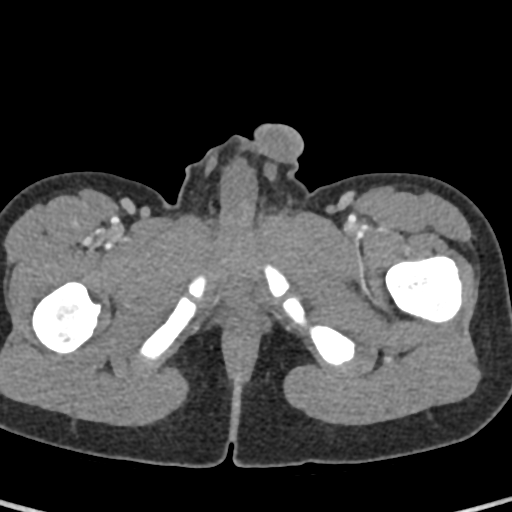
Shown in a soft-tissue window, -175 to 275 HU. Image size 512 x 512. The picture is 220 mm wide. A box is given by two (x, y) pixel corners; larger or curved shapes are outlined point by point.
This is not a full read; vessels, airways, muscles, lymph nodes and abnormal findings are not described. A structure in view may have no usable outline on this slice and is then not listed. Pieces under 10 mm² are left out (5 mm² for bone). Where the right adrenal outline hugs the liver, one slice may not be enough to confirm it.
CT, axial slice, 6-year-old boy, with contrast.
Structures:
[{"structure": "right proximal femur", "location": ["outline (73, 282) (84, 287) (90, 301) (97, 304) (99, 310) (91, 335) (69, 351) (58, 351) (47, 346) (40, 339) (34, 327) (33, 315) (36, 307) (48, 295)"]},
{"structure": "left proximal femur", "location": ["outline (435, 257) (453, 261) (461, 284) (458, 308) (450, 318) (444, 321) (433, 321) (402, 309) (386, 283) (386, 274) (393, 266)"]},
{"structure": "other bones", "location": ["outline (183, 297) (187, 298) (195, 305) (193, 315) (173, 341) (158, 356) (155, 358) (149, 358) (145, 356) (141, 352) (144, 343) (167, 321) (178, 302)", "(189, 277)-(205, 297)", "(265, 266)-(288, 296)", "(283, 298)-(304, 323)", "outline (315, 326) (326, 326) (331, 328) (351, 341) (354, 345) (353, 356) (349, 360) (344, 361) (338, 365) (326, 361) (318, 351) (311, 337) (311, 329)"]},
{"structure": "skin surface", "location": ["outline (269, 124) (286, 126) (297, 135) (301, 145) (301, 173) (312, 184) (327, 184) (369, 173) (418, 174) (452, 186) (480, 210) (493, 230) (510, 271) (507, 275) (511, 296) (510, 404) (474, 435) (438, 449) (367, 463) (271, 469) (234, 464) (204, 468) (150, 465) (77, 453) (1, 431) (1, 205) (39, 180) (79, 171) (113, 174) (169, 193) (209, 150) (228, 139)"]}]